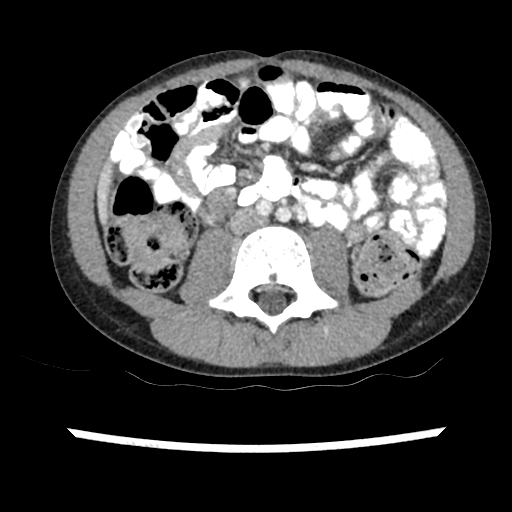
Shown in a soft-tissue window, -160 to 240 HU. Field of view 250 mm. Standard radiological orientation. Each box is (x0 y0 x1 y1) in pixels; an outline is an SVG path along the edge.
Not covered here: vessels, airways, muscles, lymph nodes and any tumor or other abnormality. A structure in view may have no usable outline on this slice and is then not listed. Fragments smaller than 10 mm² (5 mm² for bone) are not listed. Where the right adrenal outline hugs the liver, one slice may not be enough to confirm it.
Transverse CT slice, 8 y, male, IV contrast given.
Structures:
[{"structure": "liver", "location": ["outline M108 157L111 160L112 169L107 196V215L105 221L102 222L98 207V183L100 173Z"], "area": "area 1.5 cm²"},
{"structure": "small bowel", "location": ["outline M219 77H246L263 87L288 84L295 79L337 81L366 89L378 102L399 105L429 138L445 177L447 228L435 251L424 259L393 229L383 227L354 243L329 224L314 227L305 209L288 195L277 202L260 197L251 205L236 204L233 214L223 225L206 226L182 199L159 202L144 177L117 170L110 152L114 138L148 99L166 88Z with a hole M339 118L350 119L353 128L328 147L330 162L352 159L376 137L388 140L386 148L365 163L348 182L300 176L289 168L282 156L269 154L262 160L260 178L241 189L235 200L222 192L226 185L237 179V168L230 163L214 164L207 158L218 147L220 136L232 124L242 122L237 137L245 145L257 141L284 142L300 155L311 158L315 155L314 134Z"], "area": "area 84.4 cm²"},
{"structure": "large bowel", "location": ["outline M123 174L142 178L159 204L184 203L197 222V235L187 251L183 277L162 293L136 286L130 279L129 268L115 263L105 246L110 193L114 180Z", "outline M263 63H272L285 68L291 73L290 80L279 83L260 84L256 79L255 70L260 64Z", "outline M382 229L393 232L403 244L413 248L419 255L421 267L412 279L385 295L369 297L362 294L354 285L353 266L359 247Z"], "area": "area 27.7 cm²"},
{"structure": "bone", "location": ["outline M273 226L291 230L301 238L310 258L316 285L336 302L333 307L315 309L305 318L290 316L274 332L255 316H238L231 310L213 307L209 302L230 284L242 242L251 233Z with a hole M261 283L267 286L288 285L297 293V299L280 314L269 316L247 296L252 287Z"]},
{"structure": "body surface (skin)", "location": ["outline M225 50L261 56L314 50L340 56L405 86L426 101L452 127L477 167L487 196L491 223L489 258L483 280L470 305L453 324L401 355L354 373L331 377H210L180 371L142 357L102 334L78 312L60 284L50 244L54 197L74 146L95 117L132 86L182 60Z"]}]